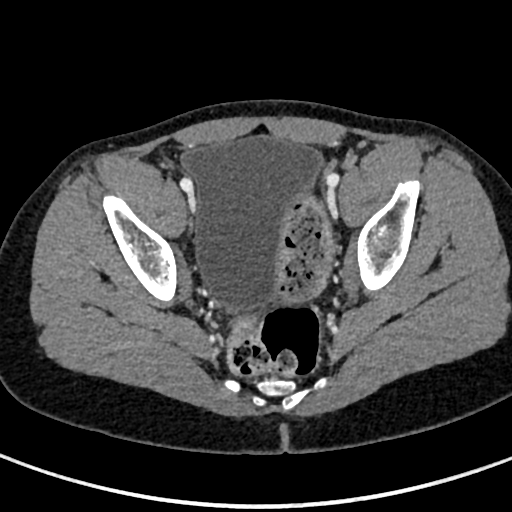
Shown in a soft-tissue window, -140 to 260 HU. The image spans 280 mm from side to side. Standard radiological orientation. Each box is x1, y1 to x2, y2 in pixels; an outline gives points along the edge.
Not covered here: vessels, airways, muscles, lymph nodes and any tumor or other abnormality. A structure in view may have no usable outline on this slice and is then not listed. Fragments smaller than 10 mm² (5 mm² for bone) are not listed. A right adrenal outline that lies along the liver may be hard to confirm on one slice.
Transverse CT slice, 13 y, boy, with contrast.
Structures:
Large bowel at x1=225 y1=310 x2=271 y2=379; outline [307, 192, 320, 197, 325, 206, 334, 236, 335, 257, 330, 279, 322, 293, 313, 299, 294, 302, 285, 300, 279, 293, 281, 250, 290, 208]. The bladder is at outline [258, 134, 313, 147, 322, 154, 323, 160, 315, 183, 295, 197, 287, 209, 279, 247, 275, 297, 260, 307, 230, 310, 212, 297, 200, 272, 194, 250, 197, 184, 179, 156, 184, 151]. Rectum at outline [282, 305, 313, 305, 321, 318, 322, 340, 319, 365, 305, 380, 287, 379, 275, 375, 272, 361, 259, 336, 262, 317, 271, 308]. Bone: outline [106, 196, 122, 199, 136, 217, 170, 247, 176, 266, 176, 285, 174, 294, 169, 300, 161, 300, 149, 292, 128, 265, 103, 207]; x1=225 y1=381 x2=239 y2=391; x1=253 y1=396 x2=265 y2=405; x1=258 y1=381 x2=294 y2=395; x1=283 y1=390 x2=307 y2=408; x1=315 y1=379 x2=325 y2=386; outline [414, 180, 419, 183, 419, 190, 406, 255, 386, 284, 374, 290, 369, 289, 360, 275, 357, 258, 359, 235, 371, 217, 391, 199, 398, 184]. The body surface (skin) is at outline [262, 98, 305, 100, 378, 117, 426, 122, 464, 142, 510, 180, 510, 402, 460, 423, 409, 439, 339, 453, 254, 459, 164, 451, 72, 429, 41, 417, 1, 388, 1, 236, 42, 181, 71, 152, 95, 140, 144, 128, 203, 106].